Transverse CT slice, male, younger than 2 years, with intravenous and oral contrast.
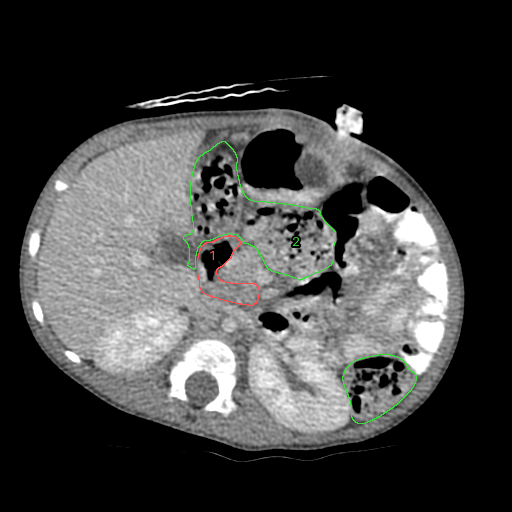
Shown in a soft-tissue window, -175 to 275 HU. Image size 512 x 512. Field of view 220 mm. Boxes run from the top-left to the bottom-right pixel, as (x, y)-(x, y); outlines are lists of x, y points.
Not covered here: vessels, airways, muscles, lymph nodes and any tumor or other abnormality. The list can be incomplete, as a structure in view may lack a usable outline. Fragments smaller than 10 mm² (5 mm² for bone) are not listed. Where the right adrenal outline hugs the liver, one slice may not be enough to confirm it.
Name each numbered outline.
1: duodenum
2: large intestine
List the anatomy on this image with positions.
Liver: outline (196, 129) (203, 130) (204, 137) (188, 182) (191, 230) (180, 234) (164, 227) (158, 232) (157, 240) (169, 262) (186, 268) (193, 275) (198, 305) (187, 308) (149, 304) (126, 311) (98, 332) (92, 356) (86, 359) (57, 336) (38, 296) (39, 259) (51, 215) (80, 172) (96, 158) (129, 144)
Right kidney: outline (151, 306) (174, 308) (186, 315) (188, 326) (178, 342) (157, 363) (145, 369) (110, 371) (98, 367) (94, 362) (94, 356) (101, 333) (122, 316)
Gallbladder: (160, 230)-(187, 263)
Large intestine: outline (221, 141) (225, 141) (236, 154) (239, 183) (249, 199) (320, 211) (335, 231) (331, 265) (299, 280) (268, 269) (253, 246) (230, 233) (204, 240) (197, 248) (195, 268) (187, 265) (189, 248) (183, 236) (193, 229) (190, 205) (192, 171) (198, 157); outline (378, 354) (390, 354) (402, 359) (415, 373) (416, 380) (411, 390) (392, 408) (370, 421) (357, 423) (351, 417) (350, 401) (342, 376) (351, 362)
Spinal canal: (186, 372)-(217, 405)
Duodenum: outline (228, 235) (235, 236) (241, 243) (233, 251) (230, 258) (216, 270) (217, 276) (226, 282) (256, 284) (259, 294) (256, 303) (253, 305) (240, 304) (212, 297) (203, 293) (199, 287) (197, 258) (201, 246) (206, 242) (211, 242)
Pancreas: (218, 246)-(260, 281)
Stomach: outline (274, 124) (297, 130) (328, 152) (339, 164) (337, 189) (319, 205) (253, 198) (244, 190) (238, 170) (240, 150) (254, 133)
Small intestine: outline (348, 169) (381, 174) (400, 187) (420, 210) (439, 245) (448, 276) (448, 310) (439, 348) (422, 374) (411, 368) (399, 354) (388, 351) (353, 358) (338, 374) (310, 351) (289, 353) (254, 322) (246, 307) (258, 304) (260, 288) (272, 283) (277, 273) (301, 282) (333, 265) (337, 233) (323, 217) (321, 206) (338, 191) (341, 173)
Left kidney: outline (254, 343) (262, 344) (270, 352) (291, 390) (302, 391) (314, 400) (321, 398) (323, 392) (299, 371) (294, 358) (300, 352) (306, 352) (325, 363) (334, 372) (345, 392) (347, 424) (329, 433) (316, 434) (295, 431) (277, 422) (255, 397) (249, 384) (249, 353)
Skeleton: (29, 231)-(39, 255); (33, 303)-(42, 320); (66, 351)-(79, 362); outline (203, 340) (220, 341) (234, 355) (235, 367) (233, 375) (235, 383) (231, 390) (230, 399) (235, 406) (227, 414) (205, 408) (219, 393) (218, 381) (205, 369) (196, 370) (186, 378) (184, 382) (186, 398) (184, 400) (169, 394) (172, 387) (170, 375) (173, 368) (184, 360) (184, 354) (194, 344)
Outer skin contour: outline (268, 108) (294, 110) (312, 116) (328, 124) (339, 136) (367, 144) (399, 165) (434, 206) (459, 261) (463, 311) (457, 341) (443, 374) (433, 390) (408, 415) (388, 429) (358, 441) (313, 449) (245, 449) (129, 413) (100, 398) (63, 371) (40, 346) (24, 311) (20, 258) (32, 211) (50, 177) (82, 143) (108, 128) (133, 120) (182, 113)